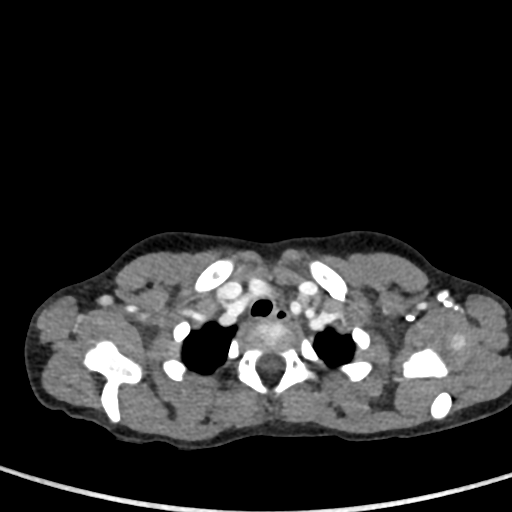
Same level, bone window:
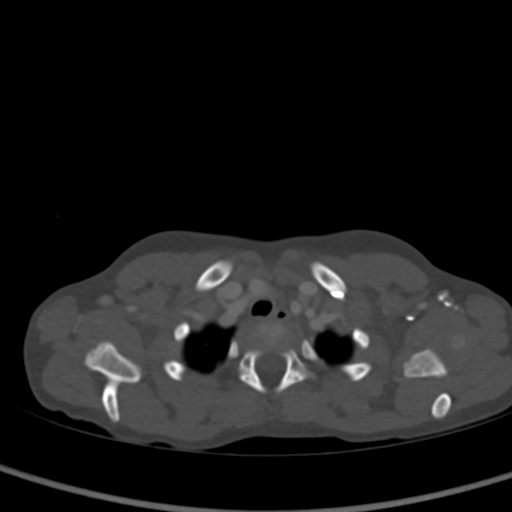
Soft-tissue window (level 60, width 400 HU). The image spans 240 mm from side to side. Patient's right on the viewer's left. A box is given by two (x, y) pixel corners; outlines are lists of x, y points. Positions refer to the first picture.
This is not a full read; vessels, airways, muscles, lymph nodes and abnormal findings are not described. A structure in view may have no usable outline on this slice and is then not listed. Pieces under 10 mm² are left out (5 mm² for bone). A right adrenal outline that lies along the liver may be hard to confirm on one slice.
Pediatric CT, axial slice, 3-year-old girl, contrast given.
On this slice:
The right lung is at (182, 322)-(235, 374). Vertebral canal: (256, 353)-(284, 380). Esophagus at (261, 307)-(289, 324). Left lung: (314, 329)-(353, 365). Bone at outline (102, 341) (111, 342) (123, 356) (136, 364) (141, 372) (139, 380) (135, 383) (122, 382) (117, 387) (119, 412) (119, 419) (117, 421) (113, 421) (110, 418) (101, 402) (102, 392) (108, 379) (99, 371) (90, 369) (84, 363) (86, 354); (163, 359)-(184, 380); (173, 321)-(189, 342); (195, 260)-(232, 291); (229, 341)-(238, 357); outline (248, 350) (259, 350) (261, 352) (256, 358) (254, 368) (261, 384) (265, 388) (264, 392) (260, 392) (254, 389) (243, 382) (239, 377) (239, 363) (244, 354); (270, 326)-(280, 336); outline (290, 349) (292, 349) (296, 353) (297, 357) (304, 365) (306, 370) (311, 374) (300, 382) (296, 382) (282, 391) (277, 392) (276, 388) (279, 385) (286, 370) (286, 359) (282, 354); (301, 339)-(317, 360); outline (313, 262) (320, 262) (324, 264) (333, 270) (343, 280) (346, 286) (346, 292) (344, 299) (342, 301) (332, 297) (329, 292) (316, 281) (311, 272) (311, 264); (342, 361)-(371, 381); (352, 327)-(369, 349); (403, 349)-(447, 377); (431, 392)-(451, 418). The body surface (skin) is at outline (350, 230) (379, 232) (396, 238) (438, 268) (510, 301) (510, 409) (450, 433) (423, 439) (346, 441) (317, 436) (252, 437) (201, 451) (188, 451) (155, 442) (131, 443) (118, 439) (95, 425) (51, 409) (33, 391) (26, 371) (24, 346) (28, 327) (37, 309) (55, 292) (97, 274) (141, 240) (164, 232) (203, 232) (251, 240) (280, 240).